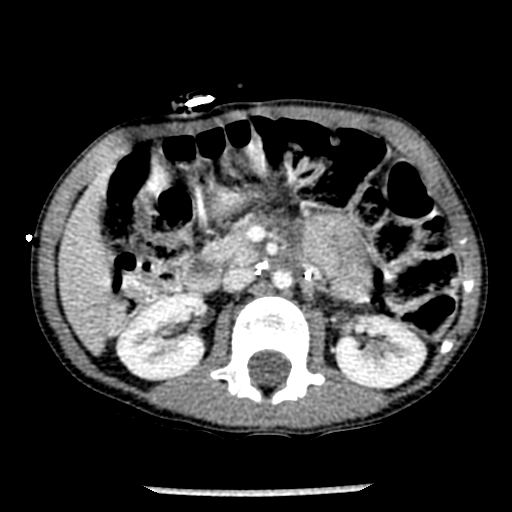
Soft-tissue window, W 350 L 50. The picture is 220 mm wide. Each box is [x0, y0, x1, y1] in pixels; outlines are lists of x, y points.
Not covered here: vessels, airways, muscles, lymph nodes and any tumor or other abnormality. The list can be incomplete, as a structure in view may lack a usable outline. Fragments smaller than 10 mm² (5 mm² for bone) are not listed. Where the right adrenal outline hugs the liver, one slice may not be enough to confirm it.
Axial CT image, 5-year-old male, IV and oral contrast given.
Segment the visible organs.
[{"structure": "spinal canal", "location": ["[250, 352, 288, 384]"]},
{"structure": "liver", "location": ["outline 111,164 114,167 99,212 100,234 109,258 108,318 103,345 100,352 95,353 80,337 64,307 60,289 60,254 66,230 78,204 98,174"]},
{"structure": "stomach", "location": ["outline 221,159 262,168 275,181 278,197 273,202 248,207 226,226 214,228 203,210 196,176 202,164"]},
{"structure": "pancreas", "location": ["outline 248,216 255,216 257,219 255,222 248,225 243,230 240,237 240,242 235,251 222,264 205,261 203,255 203,249 205,245 208,242 214,242 223,238 236,223"]},
{"structure": "duodenum", "location": ["[183, 255, 223, 291]"]},
{"structure": "small intestine", "location": ["outline 319,212 341,214 354,225 367,244 371,255 372,278 366,299 345,297 326,290 323,287 327,281 325,274 303,255 300,248 302,228"]},
{"structure": "large intestine", "location": ["outline 264,113 376,132 390,139 418,170 447,220 461,269 461,296 456,315 436,343 397,318 372,307 373,247 366,234 346,213 323,209 311,217 299,216 294,197 285,185 279,183 265,166 237,157 204,160 194,170 196,205 201,221 193,231 196,250 186,258 180,272 184,290 167,292 151,299 116,335 108,338 113,259 102,230 102,210 119,158 125,150 148,138 184,134"]},
{"structure": "right kidney", "location": ["outline 180,293 197,297 205,304 206,309 191,319 164,326 162,332 169,340 177,336 200,338 202,357 195,365 173,377 141,377 118,355 118,342 141,310"]},
{"structure": "left kidney", "location": ["outline 375,313 400,323 414,333 425,346 424,358 416,371 388,387 369,386 352,379 340,368 336,358 337,346 341,339 348,333 356,339 362,339 365,331 355,324 363,315"]},
{"structure": "bones", "location": ["outline 268,296 283,298 301,312 308,331 305,367 311,374 320,374 324,379 319,385 309,383 303,396 277,403 273,403 272,399 287,385 292,367 281,351 261,349 247,361 250,385 259,393 259,401 232,394 225,380 211,376 213,371 226,366 231,359 232,335 240,312 254,300", "[441, 342, 450, 352]", "[464, 281, 474, 292]"]},
{"structure": "skin surface", "location": ["outline 280,100 328,101 384,110 416,127 444,160 473,212 487,262 487,298 483,316 462,357 435,389 406,409 372,425 319,435 248,435 206,431 144,413 81,383 48,344 38,323 31,294 31,238 44,202 56,181 90,143 128,120 143,116 189,116 211,110 218,102"]}]